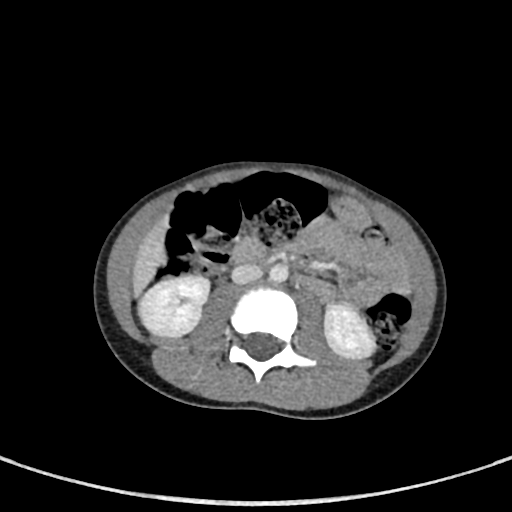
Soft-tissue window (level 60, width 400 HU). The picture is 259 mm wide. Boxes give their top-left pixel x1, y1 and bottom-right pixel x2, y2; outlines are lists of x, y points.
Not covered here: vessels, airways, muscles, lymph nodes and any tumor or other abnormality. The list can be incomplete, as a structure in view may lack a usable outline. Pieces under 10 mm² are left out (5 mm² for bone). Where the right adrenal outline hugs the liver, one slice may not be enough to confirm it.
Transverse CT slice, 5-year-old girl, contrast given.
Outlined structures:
Spinal canal at x1=244 y1=332 x2=278 y2=360. Liver: outline [162, 214, 166, 214, 167, 219, 159, 260, 151, 277, 140, 293, 135, 296, 132, 291, 132, 272, 136, 254, 146, 234]. Small intestine at x1=232 y1=237 x2=266 y2=265; outline [335, 193, 356, 197, 381, 224, 401, 259, 409, 291, 390, 289, 356, 309, 340, 301, 322, 304, 312, 293, 289, 284, 292, 265, 324, 272, 340, 271, 334, 261, 286, 250, 328, 210]. The large intestine is at outline [260, 170, 294, 172, 320, 182, 329, 190, 326, 209, 290, 244, 279, 249, 270, 249, 253, 236, 242, 236, 230, 251, 230, 266, 221, 279, 187, 273, 166, 277, 149, 285, 160, 263, 175, 196, 188, 188]; x1=362 y1=290 x2=414 y2=352. Right kidney: outline [186, 275, 201, 276, 210, 282, 208, 297, 201, 307, 198, 324, 192, 331, 181, 337, 170, 338, 151, 333, 143, 326, 138, 317, 136, 310, 138, 300, 156, 283, 167, 278]. Left kidney at x1=324 y1=303 x2=375 y2=360. The bones are at outline [288, 345, 297, 355, 311, 360, 313, 363, 311, 365, 295, 364, 287, 367, 275, 365, 268, 368, 259, 379, 257, 379, 253, 370, 247, 364, 240, 361, 232, 361, 230, 359, 230, 351, 235, 346, 243, 350, 252, 359, 262, 362, 270, 359]; outline [261, 288, 283, 292, 291, 298, 295, 305, 297, 322, 287, 342, 268, 332, 252, 331, 242, 333, 232, 323, 235, 309, 242, 297, 252, 290]. Skin surface: outline [232, 161, 306, 164, 334, 170, 396, 202, 426, 232, 445, 276, 443, 323, 428, 358, 390, 396, 356, 413, 330, 419, 298, 419, 245, 409, 199, 407, 172, 399, 149, 387, 114, 355, 102, 334, 94, 307, 94, 272, 107, 235, 121, 216, 152, 190, 202, 168].